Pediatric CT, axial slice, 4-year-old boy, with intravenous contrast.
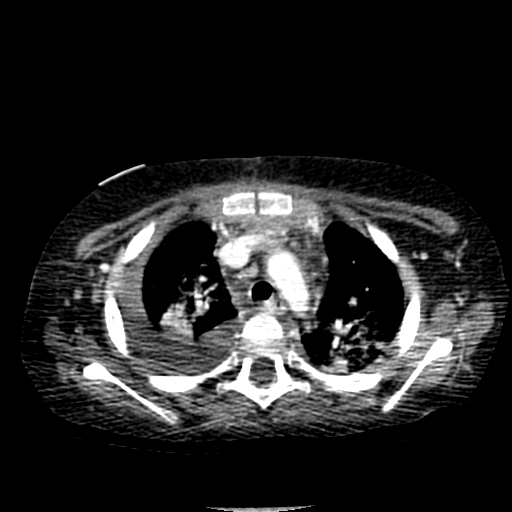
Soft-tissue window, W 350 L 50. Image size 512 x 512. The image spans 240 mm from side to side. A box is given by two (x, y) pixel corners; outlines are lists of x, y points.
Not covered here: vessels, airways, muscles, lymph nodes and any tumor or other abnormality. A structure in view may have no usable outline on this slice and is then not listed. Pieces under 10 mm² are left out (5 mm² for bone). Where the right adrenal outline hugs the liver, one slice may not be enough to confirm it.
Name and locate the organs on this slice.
Right lung: outline (190, 222) (203, 223) (214, 234) (212, 254) (218, 265) (220, 278) (211, 281) (204, 274) (199, 274) (168, 304) (157, 319) (151, 319) (143, 301) (146, 265) (166, 236); outline (218, 288) (222, 288) (227, 292) (230, 302) (235, 311) (235, 314) (232, 317) (218, 323) (206, 331) (198, 332) (195, 329) (195, 322) (199, 317) (204, 315) (209, 310) (214, 300) (212, 292); 12.0 cm². Spinal canal: outline (259, 360) (269, 361) (273, 365) (275, 373) (272, 380) (265, 383) (259, 383) (252, 379) (250, 374) (251, 368). Esophagus: (259, 301)-(286, 313). Left lung at outline (334, 220) (342, 220) (368, 237) (396, 266) (404, 289) (405, 306) (398, 330) (389, 341) (369, 340) (358, 333) (351, 334) (349, 327) (338, 321) (334, 326) (331, 359) (327, 364) (316, 365) (307, 357) (301, 336) (311, 328) (322, 295) (327, 261) (322, 244) (323, 233); 19.5 cm². Bones: outline (95, 362) (101, 364) (112, 376) (133, 391) (139, 397) (150, 402) (158, 408) (163, 408) (171, 411) (176, 417) (175, 420) (172, 423) (166, 420) (148, 405) (136, 398) (120, 385) (112, 381) (107, 381) (103, 379) (91, 379) (86, 377) (84, 375) (84, 369); outline (110, 296) (113, 298) (121, 317) (124, 344) (126, 350) (125, 353) (122, 353) (118, 350) (108, 333) (105, 309) (108, 297); outline (151, 223) (153, 225) (153, 232) (147, 243) (133, 257) (126, 260) (121, 259) (121, 256) (126, 251) (128, 245) (134, 237); outline (155, 376) (202, 377) (190, 389) (186, 391) (172, 392) (160, 389) (153, 385) (152, 378); outline (234, 352) (236, 353) (234, 357) (237, 361) (232, 369) (226, 369) (219, 373) (207, 375) (210, 374) (227, 358) (229, 358); outline (256, 316) (271, 316) (279, 324) (282, 334) (274, 353) (281, 357) (283, 369) (293, 381) (309, 385) (308, 391) (298, 388) (290, 389) (264, 407) (236, 389) (228, 389) (221, 393) (216, 390) (216, 386) (220, 382) (233, 382) (238, 377) (243, 360) (247, 358) (251, 360) (247, 378) (251, 385) (256, 388) (267, 389) (277, 382) (278, 377) (274, 360) (268, 355) (250, 353) (243, 346) (242, 333) (244, 327) (247, 322); outline (263, 192) (288, 196) (291, 199) (291, 210) (287, 212) (267, 213) (262, 213) (259, 211) (252, 213) (223, 211) (223, 200) (225, 198) (240, 193) (260, 194); outline (290, 351) (293, 352) (316, 371) (322, 374) (334, 376) (348, 376) (354, 373) (376, 374) (378, 378) (375, 384) (367, 389) (361, 389) (357, 391) (336, 391) (331, 389) (330, 386) (322, 379) (314, 376) (309, 372) (305, 370) (300, 370) (295, 367) (291, 367) (287, 358) (288, 353); (369, 227)-(397, 259); outline (441, 338) (447, 339) (451, 343) (451, 349) (449, 352) (446, 355) (433, 359) (426, 364) (400, 395) (397, 401) (390, 408) (385, 409) (385, 405) (403, 387) (417, 367) (418, 363) (424, 358) (434, 342); outline (414, 293) (417, 295) (417, 300) (419, 303) (419, 321) (416, 334) (413, 340) (414, 344) (411, 345) (402, 354) (400, 352) (402, 347) (399, 342) (399, 332) (402, 328) (406, 309) (412, 301) (412, 295). Skin surface at outline (274, 154) (351, 157) (406, 166) (442, 182) (478, 213) (495, 241) (511, 292) (491, 354) (470, 393) (459, 403) (411, 423) (329, 438) (278, 437) (176, 443) (109, 433) (79, 425) (59, 415) (35, 384) (22, 347) (23, 315) (32, 276) (42, 250) (59, 222) (101, 182) (128, 168) (196, 158).